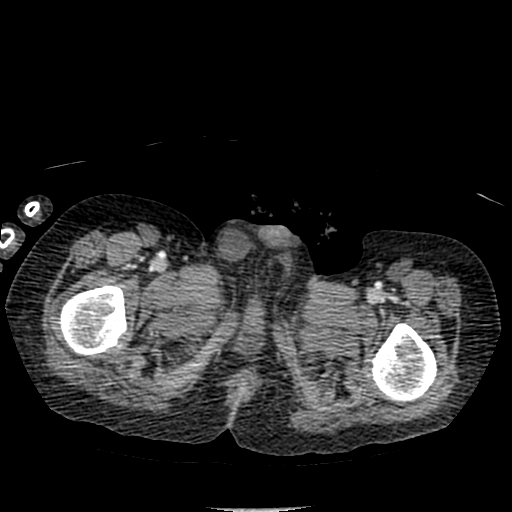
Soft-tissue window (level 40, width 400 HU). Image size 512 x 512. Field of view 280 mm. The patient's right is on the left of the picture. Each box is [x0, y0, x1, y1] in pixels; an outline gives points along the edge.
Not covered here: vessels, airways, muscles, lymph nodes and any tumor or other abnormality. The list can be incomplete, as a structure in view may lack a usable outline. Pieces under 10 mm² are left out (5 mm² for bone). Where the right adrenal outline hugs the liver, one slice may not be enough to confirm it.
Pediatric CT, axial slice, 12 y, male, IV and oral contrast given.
On this slice:
| Structure | Location |
|---|---|
| Right proximal femur | outline 107,285 116,286 122,292 125,327 112,347 99,353 83,355 73,349 63,336 62,310 73,297; 10.7 cm² |
| Gonads (testes) | [217, 228, 251, 259]; [278, 250, 293, 271]; 3.3 cm² |
| Prostate | [236, 334, 261, 354]; 1.3 cm² |
| Left proximal femur | outline 399,324 409,325 420,336 430,348 437,365 429,385 414,398 404,401 386,394 373,377 374,358 393,329; 10.6 cm² |
| Skin surface | outline 102,194 126,194 160,202 179,211 204,230 237,219 278,224 299,237 309,248 318,267 326,272 338,272 351,266 364,240 373,232 401,230 453,238 478,256 493,284 499,330 491,354 473,390 443,427 413,439 371,445 345,453 269,455 249,450 225,436 202,443 161,441 125,435 67,418 47,403 28,372 14,339 6,300 22,255 47,221 82,200 |